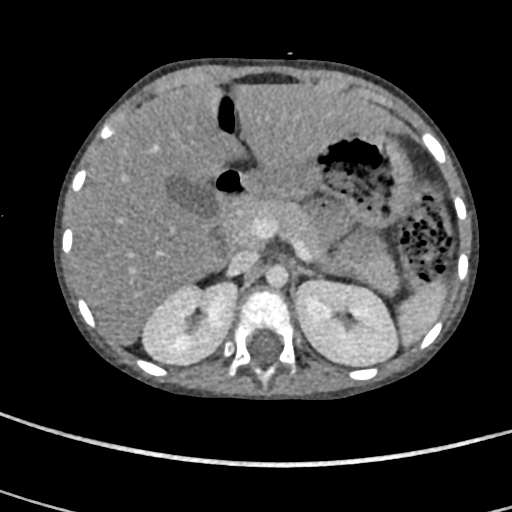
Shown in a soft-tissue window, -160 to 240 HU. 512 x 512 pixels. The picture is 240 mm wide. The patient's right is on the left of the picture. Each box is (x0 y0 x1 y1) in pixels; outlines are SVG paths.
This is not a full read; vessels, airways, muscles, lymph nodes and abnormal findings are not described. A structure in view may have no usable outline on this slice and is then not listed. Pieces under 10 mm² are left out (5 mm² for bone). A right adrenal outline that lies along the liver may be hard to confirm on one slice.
Transverse CT slice, girl, 4 years old, contrast given.
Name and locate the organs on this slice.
- Liver: outline M206 82L213 83L217 89L212 117L215 127L223 134L233 136L247 157L229 160L207 181H198L177 169L167 170L159 177V188L168 204L206 226L214 267L166 294L150 310L132 342L125 345L113 343L100 327L78 283L73 224L80 195L108 141L131 112L158 96Z; outline M236 83H308L340 90L395 116L409 133L339 135L324 143L300 165L268 169L257 161L246 141L232 91Z
- Right kidney: outline M189 282L204 291L222 282H234L237 285L231 325L219 345L198 361L183 365L157 361L143 346L142 328L153 309L164 298Z
- Gallbladder: (161 172 220 220)
- Duodenum: outline M224 168H236L243 172L245 182L251 193V198L235 206L224 218V229L232 245V250L227 263L219 270L210 248L208 227L218 218L222 208L221 200L215 192L213 185L215 177Z
- Large intestine: (215 92 236 133); outline M419 177L433 181L441 190L455 247L442 280L417 288L406 280L401 268L397 218L410 184Z
- Pancreas: outline M272 201L296 203L329 251L358 263L366 260L381 240L397 270V291L393 295H387L364 281L322 269L316 263L307 243L270 214L256 217L249 226V233L265 242L261 249L251 251L235 245L226 230L228 214L250 202Z
- Stomach: outline M380 133L389 134L396 140L411 167L407 188L395 219L389 225L373 227L343 201L322 190L292 199L253 198L246 173L255 167L268 171L298 168L336 138Z
- Spinal canal: (248 329 281 359)
- Left kidney: outline M310 281L354 284L371 291L385 306L395 328L398 342L395 352L387 359L367 366L340 364L321 354L306 337L295 308L298 289Z
- Small intestine: outline M323 195L343 204L375 232L376 242L371 252L362 260L358 261L347 254L331 250L304 209L303 206L305 204Z
- Spleen: (397 284 445 347)
- Bones: (63 230 72 251); (72 171 85 190); (79 300 93 325); (138 360 165 375); outline M264 292L276 295L285 306L287 322L292 330L293 362L290 363L280 359L284 348V337L272 325L264 324L261 327H256L246 335L245 348L249 355V360L246 363L237 365L233 374H231L232 364L237 358L236 333L240 325L243 324L245 315L243 310L255 294Z; (350 369 376 379); (422 323 441 347); (423 134 445 162); (455 198 465 218); (458 255 467 278)
- Skin surface: outline M221 57L324 60L360 68L406 93L432 119L451 146L469 185L476 211L479 237L476 276L457 327L442 347L412 373L382 387L340 399L262 401L192 397L158 389L126 374L100 356L78 329L58 282L53 249L58 197L72 160L100 118L142 77L173 62Z